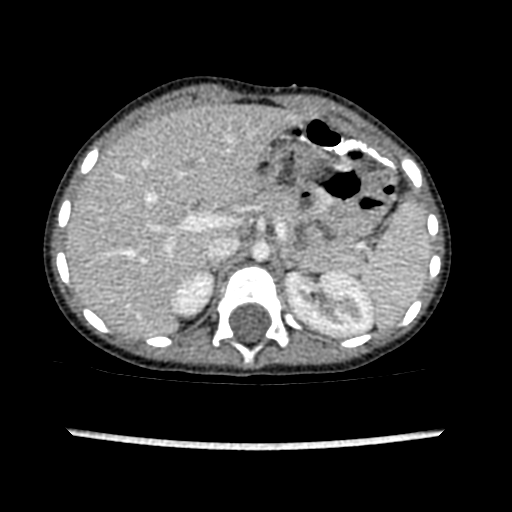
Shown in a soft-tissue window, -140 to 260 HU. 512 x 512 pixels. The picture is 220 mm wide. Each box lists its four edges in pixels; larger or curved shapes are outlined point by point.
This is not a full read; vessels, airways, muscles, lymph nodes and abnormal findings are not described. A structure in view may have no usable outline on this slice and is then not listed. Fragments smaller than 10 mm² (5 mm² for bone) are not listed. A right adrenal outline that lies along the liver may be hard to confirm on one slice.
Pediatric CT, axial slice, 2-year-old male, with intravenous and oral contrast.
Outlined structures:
[{"structure": "liver", "location": ["outline (220, 104) (282, 108) (306, 115) (309, 119) (281, 128) (257, 154) (254, 164) (255, 203) (245, 219) (240, 220) (230, 213) (193, 209) (174, 225) (142, 224) (152, 234) (165, 235) (163, 249) (172, 259) (179, 236) (202, 234) (213, 229) (224, 231) (209, 242) (207, 266) (178, 283) (169, 296) (169, 307) (178, 323) (175, 332) (144, 338) (129, 337) (94, 311) (72, 282) (67, 237) (76, 199) (104, 154) (131, 131) (171, 112)"]},
{"structure": "right kidney", "location": ["left=170, top=271, right=214, bottom=316"]},
{"structure": "vertebral canal", "location": ["left=232, top=305, right=267, bottom=339"]},
{"structure": "pancreas", "location": ["left=257, top=189, right=297, bottom=221", "outline (317, 245) (342, 248) (354, 253) (364, 262) (364, 267) (361, 274) (356, 275) (341, 267) (335, 267) (323, 272) (315, 272) (297, 266) (286, 256) (286, 254) (300, 258) (308, 256)"]},
{"structure": "stomach", "location": ["left=267, top=143, right=305, bottom=194"]},
{"structure": "large bowel", "location": ["outline (314, 116) (319, 116) (327, 120) (346, 136) (363, 140) (379, 150) (398, 166) (400, 174) (395, 174) (385, 165) (360, 149) (351, 149) (344, 155) (336, 155) (298, 139) (278, 138) (287, 128) (295, 125) (305, 125)"]},
{"structure": "left kidney", "location": ["outline (335, 269) (351, 275) (367, 289) (374, 311) (373, 325) (367, 331) (343, 338) (331, 337) (311, 330) (292, 311) (284, 289) (287, 273) (305, 272) (318, 279)"]},
{"structure": "duodenum", "location": ["left=287, top=222, right=315, bottom=256"]},
{"structure": "small bowel", "location": ["outline (308, 147) (336, 157) (358, 150) (398, 179) (397, 195) (390, 210) (368, 236) (359, 240) (321, 243) (310, 222) (299, 216) (295, 195) (305, 181)"]},
{"structure": "spleen", "location": ["outline (409, 194) (424, 209) (424, 226) (429, 240) (427, 270) (421, 287) (402, 316) (390, 328) (381, 330) (376, 323) (372, 293) (362, 277) (398, 207)"]},
{"structure": "bone", "location": ["left=56, top=252, right=68, bottom=282", "left=58, top=200, right=70, bottom=226", "left=81, top=149, right=98, bottom=173", "left=84, top=309, right=107, bottom=332", "left=147, top=336, right=170, bottom=347", "outline (246, 267) (256, 268) (265, 272) (275, 286) (275, 294) (281, 306) (279, 311) (280, 319) (287, 338) (287, 343) (284, 346) (275, 339) (266, 336) (272, 319) (269, 312) (257, 302) (245, 302) (237, 305) (228, 317) (228, 323) (232, 331) (231, 337) (220, 339) (218, 345) (213, 343) (220, 318) (218, 306) (224, 296) (229, 279) (238, 270)", "left=234, top=344, right=260, bottom=362", "left=288, top=316, right=297, bottom=327", "left=342, top=334, right=370, bottom=347", "left=400, top=301, right=420, bottom=325", "left=402, top=159, right=421, bottom=187", "left=427, top=214, right=438, bottom=235", "left=429, top=255, right=440, bottom=277"]},
{"structure": "body surface (skin)", "location": ["outline (192, 76) (225, 77) (263, 85) (309, 86) (333, 92) (375, 116) (417, 154) (441, 198) (449, 225) (451, 255) (447, 281) (437, 305) (407, 341) (364, 366) (340, 373) (202, 376) (149, 370) (126, 363) (91, 343) (68, 321) (52, 294) (44, 266) (46, 221) (66, 169) (84, 143) (129, 102) (157, 86)"]}]